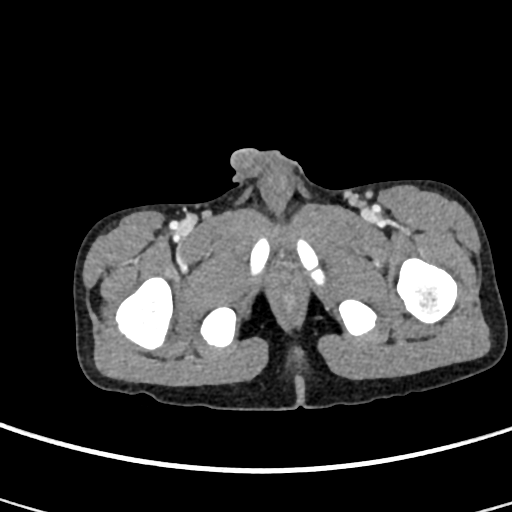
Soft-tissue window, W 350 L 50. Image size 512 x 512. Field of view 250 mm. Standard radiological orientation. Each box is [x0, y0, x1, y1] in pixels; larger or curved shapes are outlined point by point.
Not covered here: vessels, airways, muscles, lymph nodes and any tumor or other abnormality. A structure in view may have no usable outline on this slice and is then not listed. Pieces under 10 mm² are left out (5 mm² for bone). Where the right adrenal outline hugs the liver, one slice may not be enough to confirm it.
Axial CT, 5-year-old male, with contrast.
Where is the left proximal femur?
Outline 409,258 417,258 444,270 455,282 456,294 453,306 446,314 435,321 426,323 416,317 406,308 397,291 401,265; 6.8 cm².
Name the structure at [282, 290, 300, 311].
Rectum.
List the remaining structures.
Right proximal femur: outline 155,277 162,278 170,288 172,312 163,342 158,347 149,349 139,345 122,333 116,323 116,312 126,298 145,281; 7.0 cm²
Other bones: [200, 307, 235, 347]; [250, 238, 269, 273]; [297, 240, 317, 270]; [311, 269, 323, 283]; [339, 299, 376, 335]
Skin surface: outline 249,148 278,152 291,159 315,182 334,189 388,180 430,180 445,184 465,197 477,213 487,236 497,285 510,317 510,345 503,354 484,371 442,387 323,409 225,411 199,406 182,407 136,394 108,391 94,384 78,359 72,292 76,259 87,234 103,218 120,210 149,204 196,203 217,196 230,182 235,156